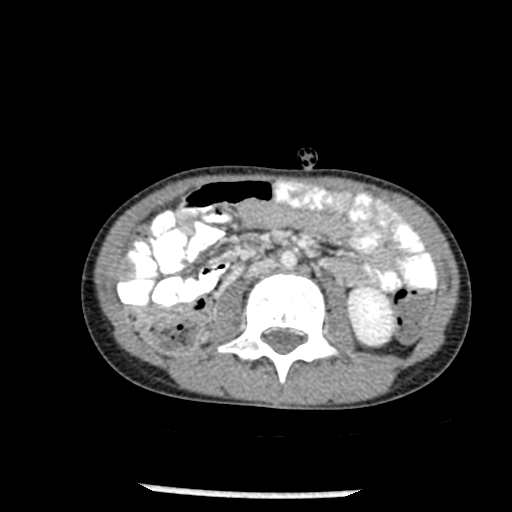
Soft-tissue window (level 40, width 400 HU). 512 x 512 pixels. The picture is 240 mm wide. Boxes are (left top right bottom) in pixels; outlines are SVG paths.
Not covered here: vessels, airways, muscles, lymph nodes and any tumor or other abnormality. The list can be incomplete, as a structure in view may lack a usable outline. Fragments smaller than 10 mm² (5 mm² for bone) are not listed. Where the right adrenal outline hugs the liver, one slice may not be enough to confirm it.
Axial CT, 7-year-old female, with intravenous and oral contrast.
Structures:
[{"structure": "small bowel", "location": ["outline M248 179L301 182L343 192L362 191L386 200L410 222L425 242L435 267L437 288L397 286L386 293L371 285L342 284L322 263L347 256L348 251L309 235L264 227L223 236L184 270V274L194 275L213 255L233 257L231 267L213 289L209 311L128 304L118 300L113 287L136 279L137 263L130 252L136 249V243L148 244L153 240L151 220L156 215L180 203L205 182Z"], "area": "area 50.1 cm²"},
{"structure": "large bowel", "location": ["outline M144 220H146L149 223L151 231L150 240L147 242L135 240L131 244L132 249L126 252L133 261V277L125 280H114V268L119 257L124 251L125 240L131 228Z", "outline M127 308L190 312L204 318L207 321V326L201 340L192 350L179 356H166L153 349L136 333L126 316L125 309Z", "(392 288 434 345)"], "area": "area 12.3 cm²"},
{"structure": "left kidney", "location": ["(349 288 393 344)"], "area": "area 4.4 cm²"},
{"structure": "bone", "location": ["outline M270 275L302 278L318 288L324 307L321 334L335 350L334 353L310 361L294 360L282 382L273 360L268 356L243 358L234 352L218 350L245 331L250 294L257 284Z with a hole M271 326L301 330L308 335V340L288 354H278L259 337L263 330Z"]},
{"structure": "body surface (skin)", "location": ["outline M212 167L314 168L320 171L332 167L350 170L389 181L427 203L455 238L465 260L471 289L467 331L448 366L423 387L397 399L366 407L331 410L278 409L181 399L148 390L117 372L96 347L83 314L81 282L90 247L107 219L141 190L179 172Z"]}]